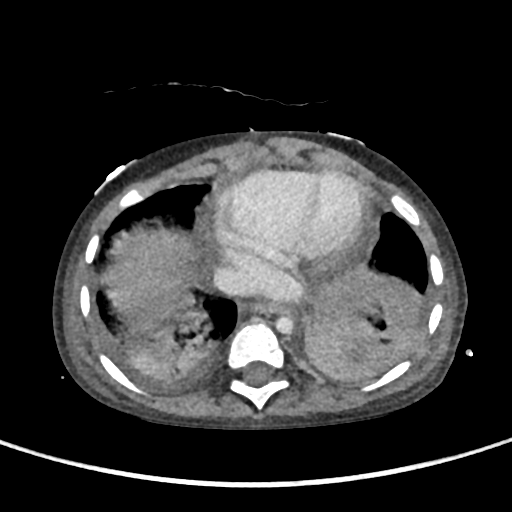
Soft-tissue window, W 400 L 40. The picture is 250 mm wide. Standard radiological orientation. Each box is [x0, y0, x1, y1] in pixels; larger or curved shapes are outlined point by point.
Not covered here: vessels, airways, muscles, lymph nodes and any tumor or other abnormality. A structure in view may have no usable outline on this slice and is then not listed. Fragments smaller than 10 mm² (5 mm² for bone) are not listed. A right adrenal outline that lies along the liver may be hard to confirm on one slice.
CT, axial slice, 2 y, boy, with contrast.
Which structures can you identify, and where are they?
[{"structure": "right lung", "location": ["outline 194,184 206,185 208,190 195,207 193,221 188,227 167,223 159,218 152,218 143,219 110,235 108,234 115,219 128,208 163,190", "outline 207,296 230,300 235,304 235,326 232,331 223,339 214,339 210,336 211,323 208,312 204,306 204,300"]},
{"structure": "liver", "location": ["outline 158,230 179,233 189,239 195,256 195,269 188,288 171,315 153,327 136,331 127,324 118,305 114,280 116,257 127,239"]},
{"structure": "heart", "location": ["outline 257,169 335,170 359,181 372,199 373,223 367,242 326,266 315,278 306,297 299,302 260,300 222,293 211,284 204,270 203,224 213,197 231,179"]},
{"structure": "spinal canal", "location": ["outline 253,362 264,363 272,371 271,377 261,385 251,384 244,379 244,369"]},
{"structure": "esophagus", "location": ["[250, 304, 290, 315]"]},
{"structure": "left lung", "location": ["outline 389,213 401,219 412,230 421,244 427,270 427,282 421,291 402,277 383,271 375,265 373,253 380,239 381,221"]},
{"structure": "bones", "location": ["[80, 286, 89, 315]", "[85, 236, 97, 262]", "outline 101,356 106,357 139,391 135,391 115,379 104,367 100,359", "[120, 190, 141, 206]", "outline 259,324 263,324 274,335 277,347 282,353 281,365 276,367 263,360 253,359 244,365 233,367 229,360 234,339 246,326 256,326", "outline 234,381 240,382 246,386 253,388 261,388 270,382 280,381 285,381 287,385 273,392 259,408 248,397 234,391 231,388 232,383", "outline 403,362 408,362 409,365 397,377 372,389 364,389 367,386 377,382 390,370", "[392, 196, 418, 224]", "[429, 304, 441, 332]", "[430, 255, 442, 284]"]},
{"structure": "skin surface", "location": ["outline 246,130 329,132 358,140 398,166 441,215 465,278 465,317 453,362 437,386 417,402 388,415 317,427 180,427 145,421 111,409 89,395 68,372 54,338 52,295 68,235 92,196 141,156 192,138"]}]